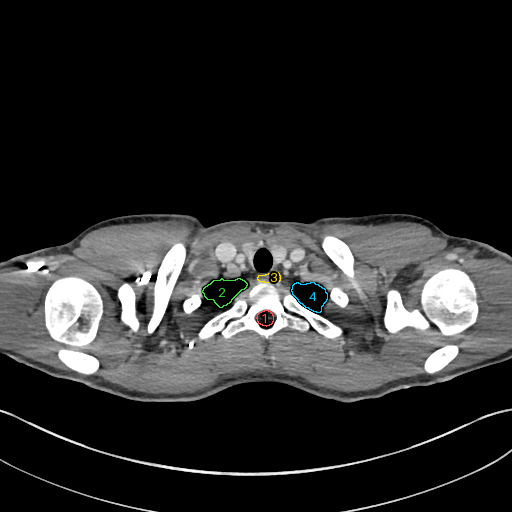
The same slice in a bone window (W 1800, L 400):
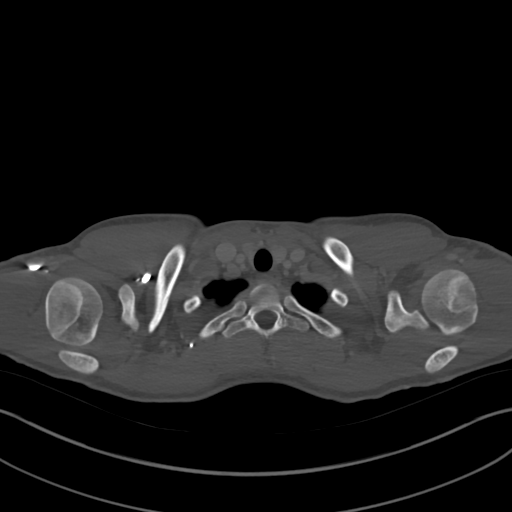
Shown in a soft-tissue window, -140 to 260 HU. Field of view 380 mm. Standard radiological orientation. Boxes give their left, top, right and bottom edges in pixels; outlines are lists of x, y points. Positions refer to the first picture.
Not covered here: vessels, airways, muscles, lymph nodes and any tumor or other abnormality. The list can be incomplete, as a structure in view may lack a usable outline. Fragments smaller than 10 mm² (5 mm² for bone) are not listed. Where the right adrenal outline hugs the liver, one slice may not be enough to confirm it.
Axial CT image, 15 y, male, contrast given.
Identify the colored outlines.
1: spinal canal
2: right lung
3: esophagus
4: left lung
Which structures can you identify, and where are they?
- Right lung: left=202, top=278, right=247, bottom=307
- Spinal canal: left=256, top=310, right=273, bottom=326
- Esophagus: left=257, top=271, right=280, bottom=282
- Left lung: left=291, top=282, right=327, bottom=312
- Bones: outline (72, 277) (82, 279) (90, 284) (101, 300) (101, 315) (95, 336) (83, 346) (72, 345) (53, 338) (45, 321) (45, 299) (49, 289) (56, 281); left=58, top=349, right=98, bottom=373; left=118, top=284, right=138, bottom=330; outline (177, 243) (180, 243) (185, 250) (184, 262) (175, 281) (165, 311) (154, 330) (149, 332) (148, 324) (154, 312) (154, 287) (158, 270) (166, 254); left=183, top=294, right=200, bottom=313; outline (238, 300) (243, 300) (246, 304) (245, 310) (242, 314) (236, 317) (230, 317) (224, 322) (221, 329) (216, 331) (207, 338) (201, 338) (199, 334) (204, 326) (216, 316) (231, 309); outline (259, 283) (265, 283) (272, 286) (275, 289) (283, 311) (286, 314) (297, 318) (301, 322) (307, 323) (307, 329) (305, 331) (300, 331) (295, 327) (286, 325) (267, 337) (255, 330) (243, 329) (229, 337) (224, 337) (222, 332) (229, 324) (239, 320) (247, 314) (253, 303) (250, 297) (250, 292) with a hole (265, 309) (270, 310) (276, 316) (273, 325) (267, 329) (260, 327) (255, 320) (255, 315); outline (287, 295) (292, 296) (305, 309) (326, 319) (339, 328) (341, 331) (340, 334) (333, 338) (330, 338) (320, 333) (303, 315) (294, 310) (289, 309) (284, 305) (284, 298); outline (328, 236) (337, 238) (349, 248) (353, 257) (353, 277) (351, 278) (347, 275) (325, 252) (323, 248) (323, 242) (325, 238); left=330, top=287, right=348, bottom=307; outline (390, 291) (395, 291) (400, 295) (402, 305) (407, 311) (411, 312) (417, 310) (428, 323) (428, 326) (424, 329) (420, 329) (412, 325) (406, 325) (395, 332) (391, 332) (386, 327) (384, 321) (388, 302) (388, 293); outline (447, 269) (459, 270) (468, 277) (475, 292) (475, 296) (471, 299) (477, 305) (475, 321) (461, 331) (450, 335) (442, 332) (428, 316) (422, 303) (422, 291) (427, 281) (438, 272); outline (447, 345) (454, 345) (457, 347) (456, 355) (442, 368) (433, 372) (427, 371) (424, 367) (426, 360) (435, 351)
- Skin surface: outline (141, 214) (181, 214) (208, 225) (238, 220) (311, 222) (330, 217) (375, 214) (407, 214) (422, 218) (452, 236) (481, 242) (510, 254) (511, 358) (438, 383) (406, 387) (355, 401) (329, 399) (275, 381) (240, 383) (189, 401) (141, 401) (50, 375) (0, 353) (2, 261) (65, 244) (105, 220)